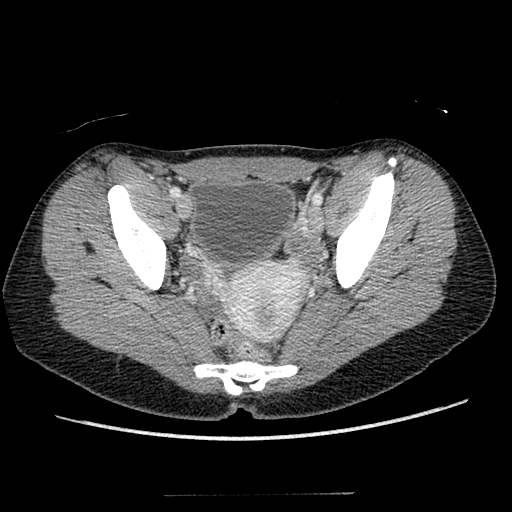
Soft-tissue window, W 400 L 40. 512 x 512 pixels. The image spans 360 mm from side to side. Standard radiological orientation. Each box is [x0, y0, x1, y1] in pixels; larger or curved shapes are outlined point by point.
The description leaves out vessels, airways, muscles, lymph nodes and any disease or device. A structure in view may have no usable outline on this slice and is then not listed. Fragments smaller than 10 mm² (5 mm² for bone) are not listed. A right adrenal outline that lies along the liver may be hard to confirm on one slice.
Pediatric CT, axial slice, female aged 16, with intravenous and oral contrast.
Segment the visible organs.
- Large intestine: outline 218,318 225,318 229,321 232,327 231,338 223,344 218,344 214,342 212,338 212,325
- Urinary bladder: outline 241,180 284,184 293,192 296,206 291,225 273,252 230,276 202,250 191,234 190,187 207,181
- Rectum: outline 235,339 244,339 265,346 271,351 271,358 266,361 235,360 231,358 228,355 226,347 231,341
- Uterus and cervix: outline 272,259 291,260 302,265 308,277 308,285 301,308 287,331 276,339 255,340 239,331 231,321 223,303 223,285 226,280
- Gonads (ovaries): outline 182,255 196,257 204,264 206,271 205,277 202,280 189,280 182,274 179,265 180,257; outline 294,232 310,236 320,243 322,252 318,259 302,260 293,256 287,251 286,243
- Skeleton: outline 115,185 126,189 133,210 165,245 163,279 156,289 144,284 118,246 108,203 108,192; outline 239,362 252,362 263,366 291,365 296,368 296,371 294,374 287,377 276,377 268,380 259,390 253,389 249,382 235,379 233,381 234,383 241,389 238,394 228,392 219,377 198,377 195,372 195,368 201,364 229,365; outline 383,174 390,174 393,179 391,209 384,235 358,280 352,285 344,287 336,273 338,240 363,206 372,179; [389, 159, 395, 165]
- Outer skin contour: outline 378,138 400,140 417,148 452,177 483,233 495,270 495,299 483,325 411,379 370,400 314,417 270,420 238,411 218,421 184,421 149,415 102,399 41,367 19,349 2,298 2,281 37,202 54,179 89,149 110,142 160,150 229,144 335,148